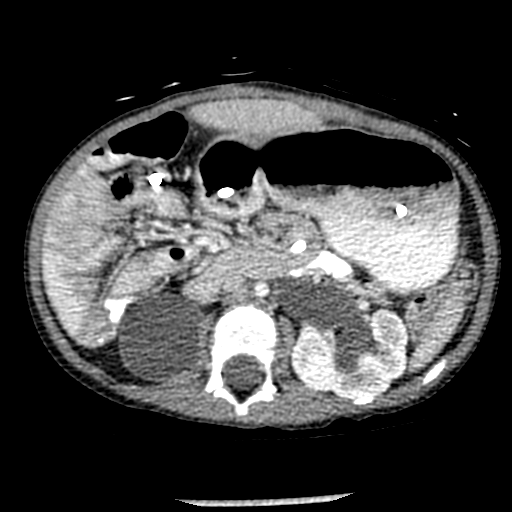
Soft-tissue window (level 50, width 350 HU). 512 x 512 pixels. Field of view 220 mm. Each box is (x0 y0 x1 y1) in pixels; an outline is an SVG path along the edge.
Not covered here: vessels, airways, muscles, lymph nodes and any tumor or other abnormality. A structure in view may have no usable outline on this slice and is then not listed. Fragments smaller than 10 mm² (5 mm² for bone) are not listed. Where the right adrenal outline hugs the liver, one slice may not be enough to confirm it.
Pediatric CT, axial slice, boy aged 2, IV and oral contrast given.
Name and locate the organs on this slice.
[{"structure": "small intestine", "location": ["outline M80 162L106 176L132 166H161L171 175L189 212L188 219L176 220L143 207L115 222L114 229L125 236V241L97 286L95 298L98 305L135 251L165 243L190 244L200 250L191 265L162 278L131 302L119 318L113 341L91 350L71 340L52 310L44 291L40 263L48 211Z", "outline M269 211L292 212L313 221L330 250L353 268L356 278L342 281L324 274H307L257 279L230 275L222 282L215 301L207 306L180 292L185 282L194 278L246 233L261 213Z"], "area": "45.7 cm²"},
{"structure": "large intestine", "location": ["outline M169 109L181 110L190 122L187 142L173 161L132 163L108 172L98 171L84 162L86 155L114 132Z", "outline M462 258L473 261L478 269L479 283L475 298L471 302H467L452 295L445 296L435 309L425 334L415 347L411 349L409 331L404 318V309L408 300L440 284L449 276Z"], "area": "12.5 cm²"},
{"structure": "right kidney", "location": ["outline M162 292L183 296L204 309L199 327V360L196 369L182 377L148 383L122 367L116 353V338L120 322L129 308L147 296Z"], "area": "12.0 cm²"},
{"structure": "liver", "location": ["outline M246 98L291 101L319 117L324 123L317 126L284 129L262 139H254L198 121L186 111L187 106L198 102Z"], "area": "7.0 cm²"},
{"structure": "stomach", "location": ["outline M340 125L423 143L440 152L457 174L462 202L459 253L447 275L428 289L402 294L384 286L360 265L337 253L308 213L281 208L271 201L254 213L221 216L205 211L195 202L194 164L212 138L234 134L260 143L282 132Z"], "area": "53.3 cm²"},
{"structure": "spinal canal", "location": ["outline M238 355L253 356L257 358L263 365L264 375L262 380L256 386L250 389L233 388L227 384L222 375L221 370L224 363L228 359Z"]},
{"structure": "left kidney", "location": ["outline M381 309L398 315L407 334L405 365L383 391L352 399L331 391L313 389L302 382L292 367L291 353L305 324L329 332L341 362L345 364L358 353L378 352L370 321L372 315Z"], "area": "11.8 cm²"},
{"structure": "spleen", "location": ["outline M449 297L459 300L464 306V313L457 328L441 351L428 364L417 372H410L408 370V364L413 353L428 332L438 308L442 302Z"], "area": "3.4 cm²"},
{"structure": "bones", "location": ["outline M250 305L267 314L273 322L275 341L269 348L273 351L269 375L275 391L272 399L254 401L247 406L246 413L238 414L233 403L224 397H216L212 390L208 392L206 386L212 372V347L215 343L214 334L218 322L235 308Z with a hole M239 352L255 355L265 365L268 372L262 389L243 404H238L222 387L219 373L222 363Z", "(354 396 372 404)", "(424 361 444 383)"]},
{"structure": "skin surface", "location": ["outline M254 78L334 94L410 122L449 144L479 179L499 233L501 263L495 302L483 335L468 360L442 388L424 401L387 415L303 431L247 430L195 423L122 405L96 393L67 373L42 342L26 298L23 249L30 212L56 166L85 138L128 112L183 90Z"]}]